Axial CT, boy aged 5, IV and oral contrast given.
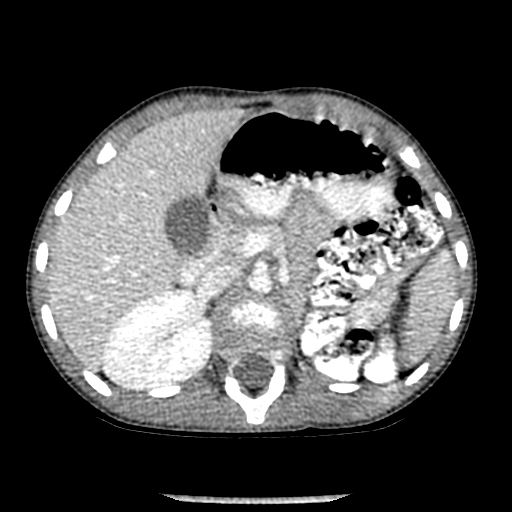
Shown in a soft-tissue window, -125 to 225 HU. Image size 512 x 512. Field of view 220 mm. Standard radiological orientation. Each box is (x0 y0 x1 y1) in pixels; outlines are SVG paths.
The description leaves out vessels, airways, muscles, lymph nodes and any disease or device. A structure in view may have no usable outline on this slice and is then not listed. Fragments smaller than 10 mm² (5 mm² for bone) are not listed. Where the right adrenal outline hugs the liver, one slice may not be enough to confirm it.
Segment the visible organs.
Spinal canal at (235 355 272 388). Liver at outline M208 107H236L245 111L213 158L211 181L205 192L179 197L164 210L162 225L165 239L170 248L184 258L178 268L177 286L138 297L116 315L103 341L100 368L92 372L68 347L48 298L49 261L60 221L89 177L113 158L135 134L174 114Z. The gallbladder is at (165 197 208 255). Spleen at outline M443 250L450 253L455 271V294L451 309L429 351L413 365L400 366L398 340L412 280L423 266Z. Stomach at outline M261 109H288L324 116L376 141L388 153L394 167L389 202L377 212L341 220L325 211L301 189L295 188L290 194L285 214L276 221H248L233 217L218 197L214 163L236 125Z. Pancreas: outline M233 220L239 223H263L277 226L283 234L285 245L283 253L278 257L265 235L253 233L246 238L242 247L243 255L249 261L248 267L241 269L228 263H224L222 261V255L230 224Z. Duodenum at outline M210 199L215 200L220 205L227 219V230L223 249L213 264L194 283L184 287L180 283V272L183 264L202 252L208 243L210 236V215L207 201Z. Small intestine: outline M295 190L303 192L321 210L336 220L315 248L309 267L304 298L297 311L294 310L288 294L291 279L290 258L288 240L282 226V221L288 213Z; outline M420 258H424V262L399 283V298L394 312L386 325L382 327L362 326L352 322L350 317L356 305L383 274L398 270L407 262Z. Large intestine at outline M399 165L421 185L428 204L443 226L444 236L431 250L405 261L396 269L382 272L358 297L349 314L348 320L355 326L391 334L394 380L391 383H373L359 378L351 382L340 381L314 369L300 350L299 335L312 263L318 247L333 228L374 216L387 208Z. The right kidney is at outline M176 289L191 292L209 321L212 337L208 360L191 376L150 389H129L110 380L104 371L102 357L108 333L117 318L144 298Z. The bones are at (35 242 48 271); (41 305 57 338); (55 190 71 215); (84 371 110 395); (97 143 115 163); (150 384 179 397); outline M276 366H279L283 369V388L279 395L268 406L264 414L263 421L261 423H250L247 420L245 411L227 393L225 388L226 378L228 377L234 379L238 383L237 384L239 386V391L241 393L251 399H256L269 389V384L276 370Z; outline M249 301H253L260 306L267 308L271 312L276 313L271 316L272 318L268 323L264 320L262 322H259L247 319L245 316L239 318L236 321L232 314L233 309L241 310L242 306Z; (330 383 357 392); (400 147 419 167); (405 363 428 384); (435 192 451 217); (449 299 463 330); (455 241 467 267). The skin surface is at outline M194 85L249 90L315 86L353 94L376 105L402 124L423 147L449 185L463 211L475 249L477 285L473 312L462 343L445 371L402 410L374 423L344 429L277 433H192L151 429L123 423L91 406L64 381L46 356L28 310L26 267L32 235L48 196L80 153L116 118L157 93Z.